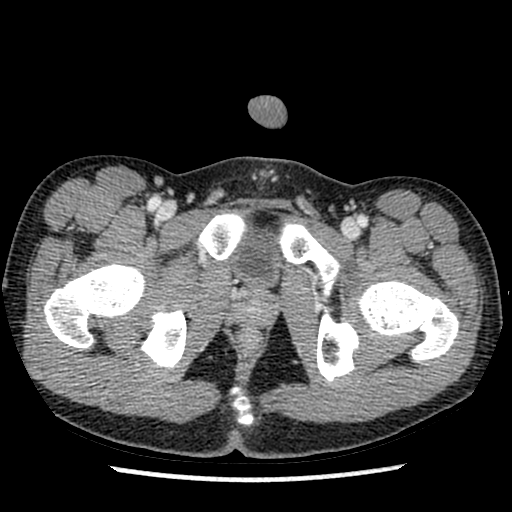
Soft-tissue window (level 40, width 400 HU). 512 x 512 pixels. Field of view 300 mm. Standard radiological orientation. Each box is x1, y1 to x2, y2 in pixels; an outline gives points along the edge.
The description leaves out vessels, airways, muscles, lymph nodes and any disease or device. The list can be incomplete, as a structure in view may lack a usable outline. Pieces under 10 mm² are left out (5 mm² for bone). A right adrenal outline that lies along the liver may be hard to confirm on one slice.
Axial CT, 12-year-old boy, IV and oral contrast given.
Outlined structures:
Right proximal femur: outline [111, 264, 131, 267, 143, 275, 144, 286, 137, 302, 129, 309, 114, 315, 87, 313, 87, 330, 93, 337, 87, 347, 80, 348, 60, 339, 50, 328, 46, 317, 45, 306, 49, 298, 60, 287]
Urinary bladder: outline [251, 228, 259, 228, 267, 231, 274, 240, 279, 264, 279, 275, 274, 285, 263, 288, 251, 287, 244, 283, 231, 267, 231, 260, 236, 248, 245, 233]
Left proximal femur: outline [392, 281, 439, 300, 454, 316, 457, 323, 456, 336, 445, 352, 431, 358, 415, 358, 411, 355, 412, 350, 420, 346, 427, 337, 423, 329, 382, 333, 366, 321, 361, 310, 364, 292, 376, 284]
Other bones: outline [178, 310, 181, 311, 186, 324, 186, 338, 183, 353, 172, 367, 159, 366, 141, 347, 153, 328, 154, 322, 152, 316, 158, 312, 170, 313]; outline [223, 214, 233, 214, 240, 217, 244, 225, 239, 240, 230, 254, 226, 258, 219, 260, 208, 252, 199, 241, 199, 238, 200, 234, 210, 221, 216, 216]; outline [288, 224, 303, 226, 338, 264, 337, 272, 327, 294, 324, 292, 324, 286, 326, 283, 322, 279, 319, 268, 311, 259, 307, 259, 302, 263, 294, 263, 285, 257, 282, 251, 280, 239, 284, 228]; outline [325, 314, 336, 324, 343, 322, 348, 323, 358, 337, 357, 347, 352, 352, 353, 369, 343, 375, 336, 376, 331, 381, 321, 374, 317, 366, 316, 356, 319, 326]
Skin surface: outline [101, 154, 139, 158, 174, 172, 242, 156, 281, 158, 299, 162, 345, 182, 411, 176, 446, 187, 466, 205, 481, 226, 493, 254, 499, 282, 501, 325, 475, 386, 453, 407, 396, 435, 347, 451, 299, 459, 262, 461, 239, 455, 213, 459, 165, 455, 112, 443, 70, 425, 46, 402, 20, 355, 1, 297, 1, 271, 18, 220, 41, 181, 71, 160]; outline [260, 96, 272, 96, 280, 101, 285, 110, 285, 116, 281, 124, 276, 127, 266, 127, 257, 122, 253, 118, 250, 112, 250, 105, 253, 100]